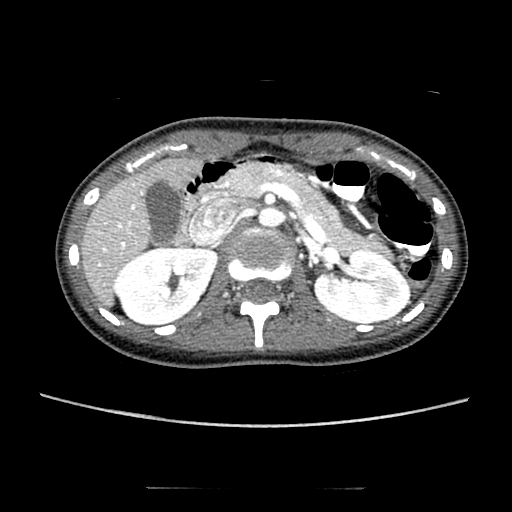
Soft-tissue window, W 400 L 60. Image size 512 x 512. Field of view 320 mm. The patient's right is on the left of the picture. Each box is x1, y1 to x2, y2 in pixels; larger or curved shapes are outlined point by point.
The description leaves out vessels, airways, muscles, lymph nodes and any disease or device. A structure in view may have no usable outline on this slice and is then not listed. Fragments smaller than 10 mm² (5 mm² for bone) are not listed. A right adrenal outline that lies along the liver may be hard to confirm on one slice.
Axial CT image, 15-year-old female, with intravenous and oral contrast.
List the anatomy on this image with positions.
The spinal canal is at x1=245 y1=277 x2=275 y2=301. Liver: outline [169, 158, 199, 159, 202, 164, 180, 187, 161, 178, 144, 188, 147, 241, 115, 272, 113, 300, 110, 307, 106, 307, 94, 295, 84, 271, 82, 246, 88, 218, 110, 188, 132, 174]; about 26.3 cm² on this slice. Gallbladder at x1=145 y1=181 x2=182 y2=245; about 7.6 cm² on this slice. Stomach at outline [256, 155, 274, 156, 279, 159, 283, 165, 263, 161, 246, 163, 232, 170, 219, 183, 209, 185, 203, 188, 193, 198, 184, 200, 181, 189, 200, 171, 208, 160, 224, 159, 235, 161]; about 5.6 cm² on this slice. Pancreas: outline [255, 163, 279, 166, 302, 178, 331, 204, 349, 230, 389, 248, 396, 262, 393, 263, 381, 252, 368, 246, 356, 247, 343, 256, 335, 246, 327, 243, 324, 230, 307, 210, 300, 195, 284, 183, 267, 180, 261, 184, 256, 197, 247, 197, 229, 191, 229, 176, 237, 169]; about 14.7 cm² on this slice. Duodenum at outline [196, 199, 198, 199, 199, 201, 188, 224, 188, 233, 192, 244, 190, 246, 175, 246, 174, 244, 178, 240, 181, 230, 184, 202, 190, 203]; about 2.1 cm² on this slice. Large intestine at outline [340, 159, 368, 162, 377, 173, 388, 168, 412, 184, 428, 203, 435, 222, 431, 249, 435, 263, 421, 291, 408, 279, 401, 262, 402, 253, 384, 238, 376, 225, 373, 185, 369, 185, 361, 200, 350, 203, 306, 174, 305, 170, 310, 165]; about 27.4 cm² on this slice. Right kidney: outline [157, 248, 204, 248, 217, 254, 217, 262, 203, 293, 188, 311, 166, 323, 148, 324, 136, 321, 126, 313, 116, 293, 115, 283, 118, 274, 130, 260]; about 23.2 cm² on this slice. Left kidney at outline [362, 248, 377, 252, 386, 258, 402, 274, 410, 288, 410, 297, 402, 309, 381, 321, 357, 322, 340, 317, 323, 305, 314, 291, 316, 279, 322, 273, 345, 281, 355, 281, 357, 277, 349, 264, 349, 257, 354, 251]; about 18.5 cm² on this slice. Skeleton at x1=69 y1=245 x2=79 y2=264; x1=84 y1=189 x2=98 y2=204; x1=100 y1=309 x2=119 y2=324; outline [148, 154, 152, 155, 131, 170, 129, 170, 126, 167, 128, 164, 132, 164]; x1=156 y1=325 x2=175 y2=335; x1=172 y1=144 x2=185 y2=149; outline [235, 259, 238, 260, 245, 267, 251, 269, 264, 268, 267, 270, 274, 270, 282, 263, 285, 263, 289, 266, 290, 272, 288, 275, 280, 279, 255, 277, 247, 280, 241, 280, 233, 277, 228, 270, 229, 264]; outline [246, 301, 255, 304, 274, 302, 277, 304, 279, 308, 277, 313, 269, 315, 264, 320, 261, 332, 262, 344, 259, 347, 255, 344, 254, 323, 252, 318, 248, 314, 242, 313, 240, 311, 242, 303]; x1=357 y1=324 x2=371 y2=331; outline [390, 161, 413, 172, 414, 176, 411, 178, 400, 169, 392, 166, 389, 163]; x1=403 y1=304 x2=423 y2=321; x1=434 y1=199 x2=445 y2=213; x1=442 y1=249 x2=451 y2=267. The outer skin contour is at outline [203, 116, 346, 122, 379, 132, 417, 155, 453, 196, 467, 239, 468, 261, 463, 283, 437, 324, 401, 351, 369, 361, 330, 367, 167, 367, 121, 355, 95, 337, 69, 306, 56, 270, 56, 236, 66, 205, 84, 178, 129, 141, 164, 124].